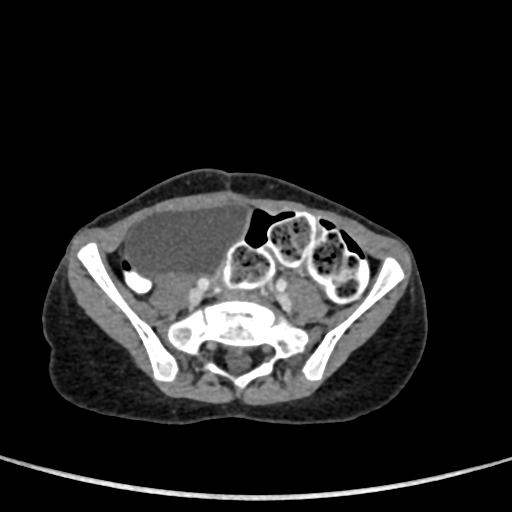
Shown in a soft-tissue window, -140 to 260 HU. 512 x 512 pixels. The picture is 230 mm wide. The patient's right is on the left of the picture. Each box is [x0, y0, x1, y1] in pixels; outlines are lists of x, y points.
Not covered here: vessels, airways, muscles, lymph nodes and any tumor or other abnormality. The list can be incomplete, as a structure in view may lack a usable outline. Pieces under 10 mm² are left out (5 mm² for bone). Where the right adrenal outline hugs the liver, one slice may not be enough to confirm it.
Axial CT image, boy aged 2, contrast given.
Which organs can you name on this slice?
Large bowel and bladder.
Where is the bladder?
Outline 228,202 245,205 249,216 243,235 228,250 216,278 184,273 145,278 128,261 124,248 126,231 146,214 162,209 200,208; area 14.7 cm².
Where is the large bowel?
Outline 123,256 125,257 131,268 141,278 150,282 150,288 147,292 139,293 133,291 127,285 123,276 121,265 121,259; outline 255,206 308,211 347,230 367,259 369,280 362,293 347,303 337,303 325,294 304,268 283,265 276,267 272,280 265,286 245,290 226,287 221,277 228,253 244,237; area 19.8 cm².
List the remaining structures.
- Bone: outline 88,244 94,244 96,246 101,262 122,299 151,329 163,348 173,358 176,365 176,372 172,379 165,381 156,378 144,343 136,328 122,309 102,289 79,258 78,254 80,250; outline 232,301 251,302 268,309 276,324 284,322 305,333 307,340 304,346 285,357 276,357 276,350 267,343 232,345 207,339 190,353 178,348 169,339 168,333 174,324 210,306; [209, 365, 218, 371]; [236, 362, 271, 386]; outline 389,258 393,259 399,265 403,274 401,279 347,326 333,346 321,376 317,379 308,378 304,373 304,367 310,357 326,335 349,318 363,303 372,290 385,261
- Body surface (skin): outline 204,168 260,173 286,180 383,226 408,246 417,264 425,295 427,333 412,376 392,400 361,417 321,425 276,425 242,419 165,425 95,413 74,405 56,390 49,374 42,313 49,283 70,241 91,220 155,184 177,174